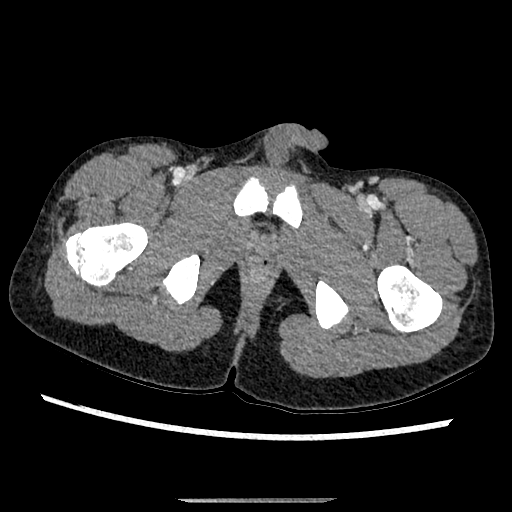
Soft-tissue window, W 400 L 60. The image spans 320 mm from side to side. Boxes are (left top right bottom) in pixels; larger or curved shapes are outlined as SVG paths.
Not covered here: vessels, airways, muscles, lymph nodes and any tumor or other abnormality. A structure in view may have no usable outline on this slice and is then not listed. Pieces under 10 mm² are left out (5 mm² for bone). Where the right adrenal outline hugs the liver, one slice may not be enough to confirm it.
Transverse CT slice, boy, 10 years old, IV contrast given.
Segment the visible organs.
[{"structure": "rectum", "location": ["(244 254 274 285)"]},
{"structure": "prostate", "location": ["(247 231 276 255)"]},
{"structure": "right proximal femur", "location": ["outline M119 223H133L143 227L147 234V244L141 253L124 266L108 283L102 286L92 285L85 281L68 262L66 242L72 235L87 228Z"]},
{"structure": "left proximal femur", "location": ["outline M392 265L406 267L441 297L440 312L436 319L426 327L403 332L391 323L378 292L377 281L381 272Z"]},
{"structure": "other bones", "location": ["(163 254 200 303)", "(233 178 268 216)", "(273 186 302 227)", "(315 281 348 328)"]},
{"structure": "outer skin contour", "location": ["outline M284 123L299 124L316 131L323 140L325 158L336 167L346 170L393 168L422 174L447 185L469 205L485 237L493 301V336L488 350L477 363L398 401L356 409L295 410L260 401L242 392L235 386L237 371L233 367L220 387L195 390L163 387L116 373L42 339L15 315L9 288L16 262L52 186L85 151L109 140L131 136H156L194 146L215 147Z"]}]